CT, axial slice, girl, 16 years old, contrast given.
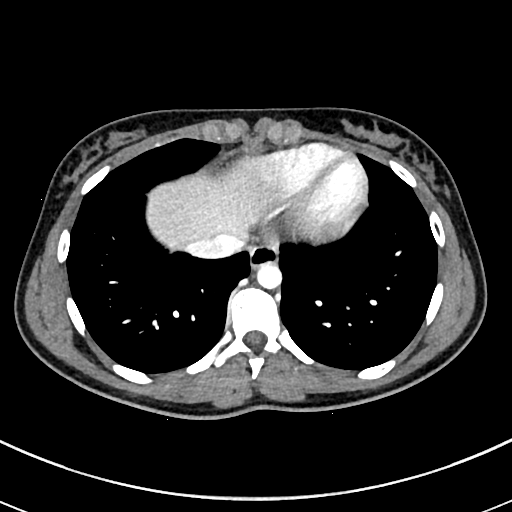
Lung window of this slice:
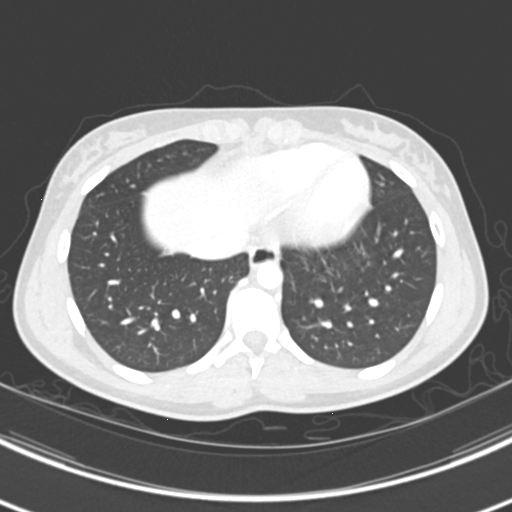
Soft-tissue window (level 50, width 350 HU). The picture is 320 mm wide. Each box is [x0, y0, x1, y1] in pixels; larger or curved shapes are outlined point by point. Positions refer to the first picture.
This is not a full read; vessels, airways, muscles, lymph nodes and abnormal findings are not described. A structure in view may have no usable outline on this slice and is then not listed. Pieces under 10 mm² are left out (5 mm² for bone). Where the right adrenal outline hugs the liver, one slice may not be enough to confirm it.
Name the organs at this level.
Right breast, right lung, liver, spinal canal, heart, esophagus, left lung and left breast.
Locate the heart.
Outline 312,143 329,144 349,151 361,164 367,179 365,206 350,229 330,242 313,243 302,238 292,225 285,198 246,163 250,157.
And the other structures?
- Right breast: outline 136,125 146,128 147,136 144,139 124,145 100,159 79,177 64,196 60,198 56,197 55,184 58,172 64,161 78,145 98,134 117,128
- Right lung: outline 185,139 210,142 217,146 217,150 196,169 159,181 143,192 146,233 164,254 182,252 202,260 229,258 240,268 248,267 249,272 229,292 221,334 204,355 188,365 167,371 141,371 111,357 86,326 68,277 70,236 84,197 112,171 145,152 with a hole 155,317 160,325 158,330 151,325
- Liver: outline 238,160 278,193 283,203 253,224 248,240 219,232 202,237 182,249 161,243 148,225 147,199 150,191 196,172 220,176
- Spinal canal: [243, 331, 267, 352]
- Esophagus: [250, 245, 278, 270]
- Left lung: outline 361,156 385,166 412,190 429,222 435,241 437,266 435,285 425,315 409,342 381,363 349,369 314,359 291,337 280,313 284,278 280,268 280,250 285,245 328,246 350,233 370,207 370,181
- Left breast: outline 342,118 360,120 381,126 398,134 414,145 439,171 449,189 451,201 449,203 443,202 410,165 393,153 375,144 346,134 340,125 339,121
- Bones: [57, 230, 69, 261]; outline 69,298 75,304 82,319 84,325 84,330 82,334 76,328 68,313 67,300; outline 106,166 109,169 102,179 88,191 82,193 82,187 85,182 95,173; outline 115,365 123,366 141,372 150,381 147,383 137,383 130,381 116,373 113,368; outline 246,288 261,290 273,299 279,320 279,333 286,330 292,341 312,362 305,363 299,359 277,337 275,341 280,347 274,352 269,352 264,349 267,336 262,331 254,329 247,331 241,339 249,351 239,351 228,356 219,366 212,362 204,370 189,373 188,367 205,356 227,332 231,337 218,348 215,353 216,357 236,338 230,304 232,298; [249, 357, 263, 378]; outline 389,361 394,362 392,368 378,378 364,379 359,377 358,375 360,372 367,368 378,366; outline 391,161 399,164 412,175 415,180 414,186 407,183 392,169 390,165; outline 438,284 441,284 443,289 442,300 433,319 428,323 426,318 427,311 434,291; [430, 212, 444, 245]
- Skin surface: outline 317,106 362,110 401,124 433,150 455,182 480,253 487,301 477,331 446,365 402,391 350,407 324,411 262,409 219,419 184,419 146,411 93,393 66,379 33,353 23,340 15,320 16,283 52,176 78,142 109,122 156,110